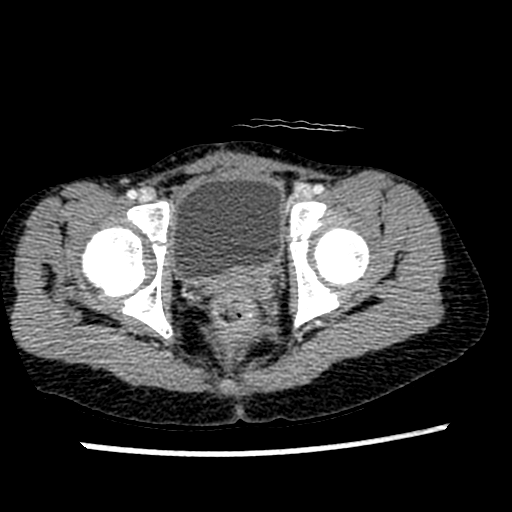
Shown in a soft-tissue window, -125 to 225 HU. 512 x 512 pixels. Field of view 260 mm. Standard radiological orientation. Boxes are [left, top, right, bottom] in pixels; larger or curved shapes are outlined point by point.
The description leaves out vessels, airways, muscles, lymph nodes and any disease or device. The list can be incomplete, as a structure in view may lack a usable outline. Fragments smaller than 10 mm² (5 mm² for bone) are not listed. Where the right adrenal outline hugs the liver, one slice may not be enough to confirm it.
CT, axial slice, girl, 10 years old, IV and oral contrast given.
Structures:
Head of the right femur at outline 109,228 127,230 139,239 143,264 141,282 131,292 114,296 108,295 94,285 84,274 82,267 82,257 87,244 94,235; area 8.7 cm². Bladder at outline 219,173 264,174 281,182 286,204 283,253 278,261 259,269 202,283 186,283 175,276 172,266 173,204 189,181; area 28.6 cm². Large bowel: outline 267,268 278,269 281,272 282,278 279,306 273,314 268,314 248,293 242,290 226,290 199,303 192,303 182,295 183,288 188,285 214,282; area 6.0 cm². Rectum at outline 232,291 242,292 251,297 262,312 262,320 248,349 229,369 221,362 200,327 206,322 207,304 217,296; area 8.3 cm². The head of the left femur is at outline 334,229 344,229 355,233 363,240 366,246 367,264 362,274 355,280 334,282 325,278 320,273 316,260 316,250 323,236; area 5.9 cm². The remaining bones are at outline 154,244 164,246 166,250 161,270 160,293 162,310 171,329 171,334 168,337 163,336 146,323 124,313 123,311 125,306 124,301 139,290 147,287 156,275 158,266 152,247; outline 162,201 166,202 169,207 169,219 165,234 165,241 163,242 159,240 151,240 146,233 128,218 127,214 128,211 135,206 154,204; outline 301,202 319,202 325,205 324,212 318,219 320,225 312,230 307,237 308,244 305,257 318,281 337,295 339,304 334,309 297,326 295,319 298,310 298,283 290,249 292,242 290,220 293,207. The body surface (skin) is at outline 233,140 267,142 322,162 380,168 402,176 432,194 454,224 485,288 488,318 475,344 444,367 361,409 309,421 241,424 221,429 151,425 99,413 43,391 22,359 1,300 1,225 28,197 55,184 85,176 130,172 182,148.